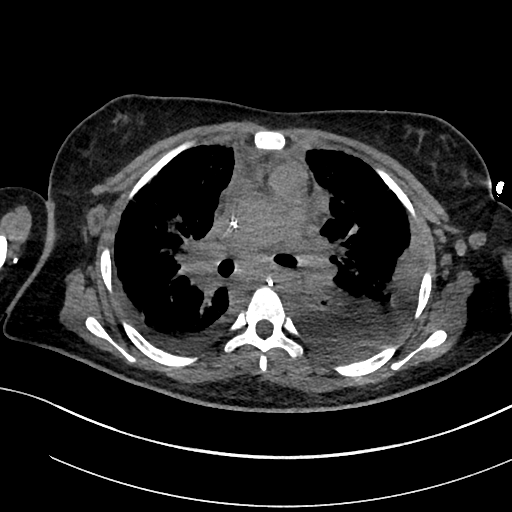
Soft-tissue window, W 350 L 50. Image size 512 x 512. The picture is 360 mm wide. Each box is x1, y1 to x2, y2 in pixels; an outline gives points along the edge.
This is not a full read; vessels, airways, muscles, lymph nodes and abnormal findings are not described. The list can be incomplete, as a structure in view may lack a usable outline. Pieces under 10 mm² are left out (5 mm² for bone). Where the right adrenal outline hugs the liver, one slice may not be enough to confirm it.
Axial CT, female aged 15.
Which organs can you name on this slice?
Right breast, right lung, thymus, vertebral canal, esophagus and left lung.
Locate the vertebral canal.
Outline [261, 320, 266, 320, 270, 322, 272, 325, 272, 332, 267, 337, 261, 337, 257, 333, 257, 323].
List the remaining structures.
- Right breast: outline [127, 105, 135, 106, 141, 110, 145, 115, 147, 121, 147, 129, 141, 135, 133, 137, 122, 135, 118, 133, 111, 125, 110, 119, 113, 113, 119, 108]
- Right lung: outline [197, 146, 230, 148, 233, 153, 231, 176, 219, 192, 209, 230, 199, 238, 183, 235, 176, 225, 182, 222, 182, 217, 177, 214, 167, 221, 166, 230, 178, 236, 181, 242, 174, 248, 163, 247, 160, 251, 172, 256, 179, 267, 171, 279, 184, 276, 189, 285, 201, 293, 200, 317, 212, 305, 216, 291, 221, 288, 227, 292, 227, 307, 202, 329, 160, 331, 147, 323, 144, 311, 134, 304, 124, 289, 114, 256, 116, 234, 122, 214, 131, 202, 136, 201, 134, 198, 139, 191, 173, 158]
- Thymus: outline [246, 146, 260, 151, 264, 155, 264, 157, 257, 163, 244, 168, 241, 166, 239, 162, 238, 154, 240, 150]
- Esophagus: outline [270, 269, 277, 270, 280, 273, 281, 282, 279, 287, 277, 288, 270, 288, 262, 283, 261, 278, 263, 273]
- Left lung: outline [313, 150, 331, 150, 358, 158, 383, 181, 403, 209, 408, 238, 395, 259, 389, 278, 383, 283, 382, 299, 374, 299, 364, 293, 353, 295, 334, 280, 338, 264, 343, 265, 348, 257, 346, 253, 350, 248, 344, 243, 358, 231, 359, 226, 354, 223, 343, 237, 332, 241, 321, 233, 322, 227, 334, 217, 330, 210, 330, 200, 334, 195, 316, 180, 306, 160] with a hole [353, 266, 358, 270, 357, 275, 349, 271]
- Bone: x1=0 y1=236 x2=6 y2=265; outline [89, 317, 95, 319, 111, 340, 131, 356, 134, 360, 130, 361, 110, 341, 104, 337, 96, 335, 89, 330, 86, 325, 86, 320]; outline [106, 250, 109, 254, 110, 260, 109, 289, 102, 277, 100, 267, 101, 256]; outline [125, 324, 133, 328, 153, 347, 172, 356, 182, 358, 195, 358, 195, 360, 189, 364, 172, 366, 160, 363, 152, 359, 139, 349, 130, 339, 124, 327]; outline [186, 142, 192, 142, 192, 144, 174, 155, 133, 194, 130, 195, 135, 185, 154, 165, 168, 153, 182, 146]; outline [265, 287, 270, 289, 279, 299, 284, 315, 280, 330, 287, 339, 301, 349, 302, 352, 300, 355, 293, 357, 282, 347, 275, 346, 262, 351, 255, 345, 245, 342, 236, 345, 231, 351, 224, 349, 227, 343, 237, 336, 242, 335, 248, 328, 247, 321, 235, 328, 232, 326, 241, 313, 246, 316, 246, 312, 256, 291] with a hole [263, 317, 268, 318, 274, 325, 272, 335, 265, 340, 259, 338, 255, 333, 255, 323]; outline [259, 132, 273, 132, 280, 134, 284, 140, 283, 145, 278, 149, 258, 147, 255, 142, 255, 136]; x1=260 y1=356 x2=266 y2=370; x1=285 y1=318 x2=296 y2=333; outline [389, 348, 393, 349, 392, 355, 386, 362, 369, 373, 358, 376, 350, 376, 342, 374, 336, 369, 357, 362, 362, 362]; outline [379, 172, 385, 173, 402, 191, 411, 204, 413, 212, 404, 204, 396, 193, 385, 182]; outline [438, 330, 441, 330, 446, 334, 445, 339, 440, 344, 433, 347, 425, 347, 414, 353, 397, 369, 392, 368, 392, 364, 400, 362, 406, 358, 434, 332]; outline [426, 274, 430, 276, 431, 287, 424, 307, 416, 316, 416, 311, 419, 302, 420, 287, 422, 280]
- Body surface (skin): outline [127, 94, 213, 98, 285, 113, 401, 110, 430, 114, 448, 122, 479, 153, 493, 197, 511, 211, 510, 340, 468, 369, 402, 397, 339, 411, 251, 413, 187, 403, 128, 383, 61, 353, 10, 338, 1, 332, 0, 323, 0, 189, 17, 186, 41, 192, 48, 185, 54, 159, 66, 137, 101, 106]